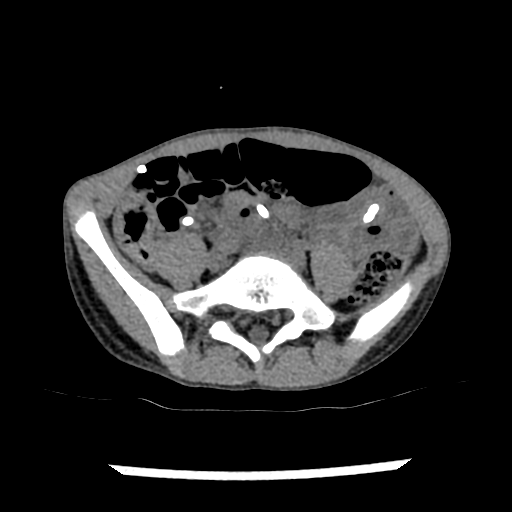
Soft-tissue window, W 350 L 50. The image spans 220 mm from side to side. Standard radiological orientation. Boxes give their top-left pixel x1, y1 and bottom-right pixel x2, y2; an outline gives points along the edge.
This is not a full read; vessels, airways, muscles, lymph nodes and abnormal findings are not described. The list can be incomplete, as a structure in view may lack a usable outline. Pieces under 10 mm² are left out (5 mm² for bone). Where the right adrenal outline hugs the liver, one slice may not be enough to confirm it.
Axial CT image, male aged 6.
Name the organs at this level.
Large intestine and small intestine.
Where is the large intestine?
Outline [139, 173, 148, 174, 156, 183, 150, 190, 145, 191, 145, 198, 152, 205, 154, 224, 154, 268, 152, 272, 136, 265, 121, 251, 112, 230, 114, 208, 125, 188]; outline [246, 136, 296, 148, 351, 154, 370, 167, 371, 181, 348, 201, 317, 207, 308, 207, 295, 199, 271, 199, 252, 185, 244, 173, 238, 141]; outline [374, 250, 388, 250, 406, 256, 409, 263, 408, 268, 401, 280, 383, 295, 363, 304, 350, 304, 346, 299, 346, 291, 354, 268].
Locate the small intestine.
Outline [232, 141, 235, 142, 245, 180, 272, 202, 292, 200, 309, 209, 326, 208, 351, 202, 377, 179, 387, 181, 415, 221, 420, 238, 417, 251, 408, 255, 386, 247, 374, 247, 354, 262, 337, 241, 323, 240, 305, 248, 290, 246, 248, 253, 226, 252, 217, 245, 216, 229, 211, 220, 201, 221, 195, 227, 159, 243, 154, 205, 146, 195, 158, 182, 146, 171, 135, 172, 138, 165, 159, 156, 192, 152].
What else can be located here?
Bones: outline [87, 212, 94, 214, 103, 238, 119, 264, 138, 283, 157, 296, 179, 329, 183, 347, 173, 354, 165, 354, 159, 350, 154, 335, 139, 308, 99, 256, 76, 231, 75, 225]; outline [256, 256, 287, 265, 331, 311, 332, 322, 325, 328, 304, 329, 297, 337, 287, 338, 266, 353, 263, 347, 294, 318, 290, 308, 256, 311, 228, 303, 214, 303, 198, 315, 177, 307, 174, 296, 206, 286, 243, 259]; outline [218, 321, 224, 322, 233, 333, 242, 337, 252, 344, 257, 349, 259, 353, 259, 358, 256, 361, 254, 361, 238, 347, 226, 341, 212, 337, 210, 333, 210, 328]; outline [405, 284, 408, 284, 410, 287, 405, 302, 397, 313, 383, 327, 372, 336, 364, 340, 351, 337, 360, 318, 364, 314, 384, 302]
Skin surface: outline [217, 128, 293, 128, 316, 132, 381, 157, 406, 172, 433, 197, 449, 230, 449, 257, 445, 273, 429, 310, 417, 328, 380, 363, 335, 385, 307, 391, 204, 389, 125, 363, 109, 353, 92, 334, 72, 294, 64, 261, 62, 212, 70, 189, 91, 174, 148, 154, 183, 136]